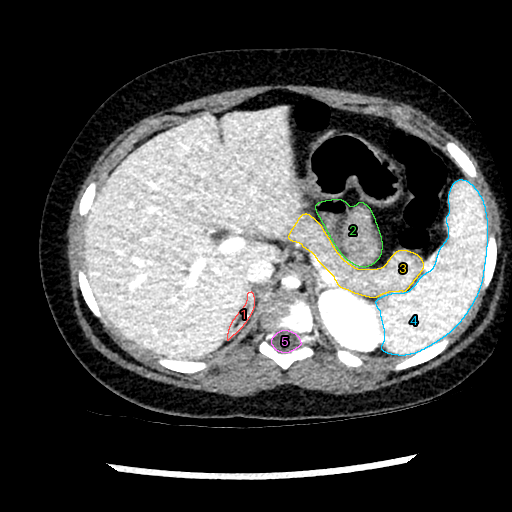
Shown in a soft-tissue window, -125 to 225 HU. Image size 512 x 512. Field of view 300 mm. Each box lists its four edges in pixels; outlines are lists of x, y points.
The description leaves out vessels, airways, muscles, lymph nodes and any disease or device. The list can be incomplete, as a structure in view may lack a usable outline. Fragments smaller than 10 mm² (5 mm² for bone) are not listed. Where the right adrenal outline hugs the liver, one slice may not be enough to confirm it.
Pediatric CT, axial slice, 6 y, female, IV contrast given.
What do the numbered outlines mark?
1: right adrenal gland
2: small intestine
3: pancreas
4: spleen
5: spinal canal
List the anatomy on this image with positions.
[{"structure": "spinal canal", "location": ["left=271, top=330, right=301, bottom=352"]},
{"structure": "liver", "location": ["outline (283, 105) (288, 108) (286, 124) (298, 215) (281, 246) (278, 259) (258, 258) (247, 267) (250, 289) (244, 292) (243, 304) (229, 321) (223, 340) (213, 351) (174, 358) (139, 346) (111, 321) (87, 273) (86, 226) (102, 187) (134, 151) (180, 124) (206, 114) (215, 114) (221, 119) (225, 114) (265, 111)"]},
{"structure": "spleen", "location": ["outline (459, 179) (468, 181) (478, 191) (487, 218) (486, 256) (477, 296) (461, 321) (436, 342) (415, 353) (387, 353) (381, 349) (384, 329) (375, 301) (387, 294) (408, 291) (433, 267) (438, 251) (448, 237) (448, 194) (452, 184)"]},
{"structure": "stomach", "location": ["outline (335, 130) (346, 130) (362, 136) (398, 165) (403, 176) (403, 189) (394, 203) (385, 207) (372, 205) (364, 201) (353, 188) (328, 198) (311, 197) (306, 193) (303, 170) (308, 152) (321, 136)"]},
{"structure": "pancreas", "location": ["outline (305, 213) (321, 225) (336, 251) (355, 268) (380, 268) (398, 250) (417, 254) (423, 262) (423, 268) (405, 291) (389, 291) (376, 297) (369, 297) (342, 288) (310, 251) (288, 238) (298, 218)"]},
{"structure": "small intestine", "location": ["outline (331, 199) (341, 199) (350, 206) (363, 202) (370, 208) (382, 241) (381, 254) (371, 265) (363, 267) (353, 264) (340, 253) (333, 243) (315, 209) (318, 202)"]},
{"structure": "large intestine", "location": ["left=293, top=97, right=332, bottom=133", "outline (395, 128) (419, 136) (434, 146) (450, 172) (441, 196) (441, 208) (431, 231) (432, 244) (420, 251) (404, 248) (397, 242) (403, 225) (401, 211) (408, 197) (408, 189) (401, 165) (386, 146) (387, 136)"]},
{"structure": "right adrenal gland", "location": ["outline (251, 291) (254, 296) (253, 310) (243, 326) (227, 340) (229, 326) (232, 320) (245, 304) (247, 299) (247, 293)"]},
{"structure": "left adrenal gland", "location": ["left=315, top=278, right=326, bottom=295"]},
{"structure": "left kidney", "location": ["outline (331, 289) (345, 290) (364, 298) (377, 309) (382, 340) (375, 349) (365, 352) (355, 351) (340, 345) (333, 338) (318, 307) (320, 294)"]},
{"structure": "bones", "location": ["left=79, top=184, right=95, bottom=214", "outline (80, 272) (82, 272) (85, 275) (90, 285) (92, 293) (98, 305) (100, 313) (99, 315) (96, 315) (93, 312) (84, 298) (79, 284)", "left=160, top=359, right=205, bottom=373", "outline (262, 342) (265, 342) (279, 354) (291, 353) (294, 350) (298, 350) (304, 347) (309, 348) (312, 351) (312, 354) (308, 357) (297, 359) (292, 362) (288, 367) (283, 368) (260, 351) (260, 345)", "left=279, top=300, right=312, bottom=332", "left=301, top=336, right=312, bottom=341", "left=338, top=350, right=361, bottom=366", "outline (444, 340) (447, 341) (445, 347) (432, 358) (402, 369) (396, 368) (398, 364) (406, 359)", "outline (449, 143) (452, 143) (457, 146) (467, 156) (475, 169) (474, 176) (470, 176) (451, 155) (447, 148) (447, 145)", "left=484, top=238, right=496, bottom=285"]},
{"structure": "skin surface", "location": ["outline (247, 48) (333, 48) (391, 60) (420, 73) (446, 91) (464, 109) (477, 129) (493, 162) (510, 213) (510, 297) (487, 358) (463, 382) (438, 398) (398, 411) (348, 419) (259, 421) (173, 417) (140, 407) (108, 389) (88, 372) (64, 340) (44, 292) (38, 245) (48, 190) (72, 143) (100, 105) (139, 75) (194, 54)"]}]